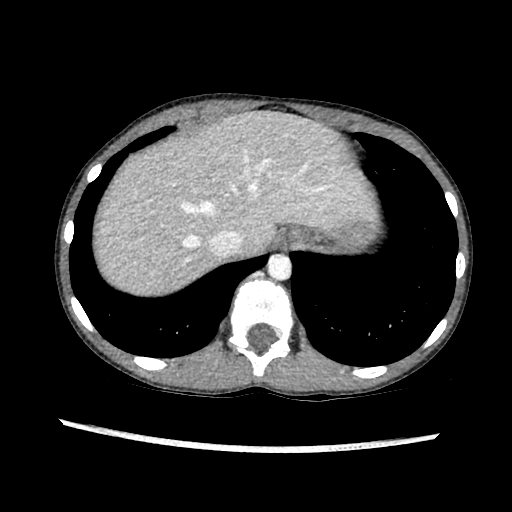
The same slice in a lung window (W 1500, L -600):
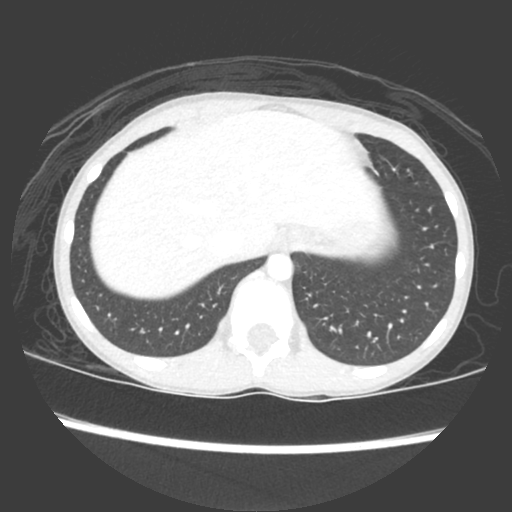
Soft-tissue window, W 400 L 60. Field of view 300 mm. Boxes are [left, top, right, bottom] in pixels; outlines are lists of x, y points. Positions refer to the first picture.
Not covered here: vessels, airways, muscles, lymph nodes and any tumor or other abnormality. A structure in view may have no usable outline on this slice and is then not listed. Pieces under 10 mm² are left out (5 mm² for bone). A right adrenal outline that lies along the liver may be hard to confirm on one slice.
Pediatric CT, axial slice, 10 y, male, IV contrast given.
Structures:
Right lung: outline 167,127 171,128 168,133 127,152 97,200 89,238 97,275 106,286 120,294 157,300 185,290 227,264 261,256 266,259 260,267 239,280 231,294 227,312 219,320 213,336 202,347 182,355 154,357 126,351 111,343 96,328 72,288 70,245 74,239 74,217 82,195 100,175 104,165 135,140; area 41.1 cm²
Liver: outline 249,111 300,116 338,133 375,195 381,231 359,217 328,226 278,222 273,238 265,247 252,254 238,255 241,236 223,229 205,243 218,260 177,289 145,295 112,285 97,263 93,231 100,206 122,167 154,146 189,136; area 111.2 cm²
Vertebral canal: [247, 324, 275, 349]
Esophagus: [276, 226, 308, 245]; area 1.7 cm²
Left lung: outline 358,133 384,138 414,156 439,185 457,231 455,284 447,310 418,347 400,359 380,365 350,365 319,351 308,337 292,297 294,264 290,256 293,252 369,259 377,257 393,241 394,229 380,188 365,171 372,163 368,152 356,138; area 75.3 cm²
Stomach: [312, 219, 376, 246]; area 4.1 cm²
Bone: [63, 221, 73, 243]; outline 73,297 77,300 87,316 92,326 91,330 88,329 74,313 71,306 71,299; [87, 164, 101, 181]; [134, 357, 165, 370]; outline 256,279 268,280 283,289 289,302 292,322 287,338 288,352 283,357 273,358 260,376 254,374 251,361 229,340 233,335 231,317 239,289 246,282 with a hole 257,322 268,323 280,338 259,357 245,349 248,345 245,337 246,331; [353, 366, 386, 378]; [424, 320, 446, 347]; [445, 192, 457, 215]; [456, 253, 465, 277]
Body surface (skin): outline 215,92 320,100 371,112 415,134 447,173 461,197 467,217 471,270 455,327 444,344 415,371 391,385 351,397 296,397 261,389 214,396 187,395 163,391 126,375 98,355 75,330 58,286 56,237 64,205 76,179 100,150 140,116 172,100